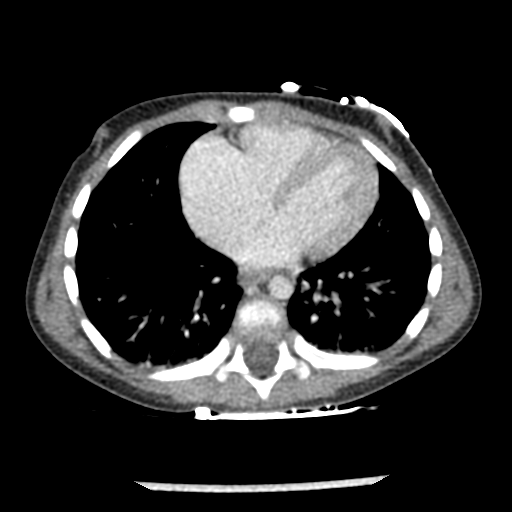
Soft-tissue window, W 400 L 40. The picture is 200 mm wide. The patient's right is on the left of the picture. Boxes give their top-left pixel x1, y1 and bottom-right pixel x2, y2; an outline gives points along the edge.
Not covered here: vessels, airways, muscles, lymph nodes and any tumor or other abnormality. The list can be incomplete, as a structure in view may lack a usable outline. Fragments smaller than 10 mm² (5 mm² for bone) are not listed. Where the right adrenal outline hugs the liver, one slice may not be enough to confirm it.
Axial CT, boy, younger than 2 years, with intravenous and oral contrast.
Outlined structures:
Right lung: outline [187, 122, 201, 122, 210, 127, 188, 145, 179, 161, 177, 192, 181, 214, 198, 241, 230, 262, 235, 269, 234, 282, 240, 293, 229, 326, 210, 349, 164, 359, 149, 353, 132, 357, 115, 349, 86, 312, 76, 274, 78, 233, 90, 196, 109, 171, 147, 135, 164, 126] with a hole [200, 289, 204, 292, 201, 309, 208, 315, 208, 322, 191, 327, 186, 338, 181, 329]
Heart: outline [256, 122, 289, 123, 327, 132, 351, 142, 370, 156, 378, 182, 375, 203, 355, 234, 332, 254, 288, 267, 245, 268, 233, 263, 189, 226, 179, 191, 180, 166, 185, 153, 208, 132]
Spinal canal: x1=242 y1=338 x2=279 y2=374
Esophagus: x1=252 y1=270 x2=273 y2=286
Left lung: outline [381, 167, 389, 171, 411, 196, 427, 235, 429, 272, 423, 300, 403, 331, 386, 345, 372, 343, 345, 348, 339, 344, 321, 344, 307, 338, 291, 324, 288, 305, 297, 292, 306, 294, 306, 300, 314, 308, 309, 316, 312, 324, 320, 318, 321, 306, 329, 302, 333, 305, 332, 312, 337, 317, 341, 315, 343, 304, 339, 293, 335, 289, 327, 289, 314, 271, 348, 244, 374, 212, 380, 199]
Bones: x1=64 y1=227 x2=77 y2=257; x1=64 y1=266 x2=77 y2=303; x1=72 y1=185 x2=90 y2=217; x1=81 y1=319 x2=110 y2=357; outline [136, 131, 140, 133, 139, 138, 114, 164, 108, 166, 108, 162, 117, 148, 132, 133]; outline [224, 338, 229, 343, 229, 351, 222, 362, 211, 373, 184, 380, 160, 380, 151, 377, 156, 372, 170, 370, 202, 359, 212, 352]; outline [282, 342, 285, 343, 287, 350, 295, 360, 296, 365, 295, 367, 286, 369, 282, 372, 270, 388, 269, 393, 265, 398, 262, 398, 257, 390, 244, 377, 244, 375, 238, 371, 227, 371, 225, 373, 226, 376, 223, 380, 219, 380, 217, 378, 216, 375, 220, 368, 222, 366, 225, 366, 232, 360, 238, 345, 242, 349, 243, 362, 248, 369, 248, 374, 251, 377, 262, 381, 274, 376, 276, 374, 274, 368, 278, 362, 280, 353, 279, 346]; x1=229 y1=107 x2=253 y2=121; outline [297, 336, 300, 336, 308, 344, 316, 349, 326, 353, 343, 355, 363, 355, 375, 358, 376, 361, 373, 364, 364, 368, 345, 370, 322, 367, 318, 368, 302, 357, 295, 350, 294, 344]; x1=298 y1=362 x2=309 y2=378; outline [363, 139, 369, 141, 377, 147, 393, 163, 395, 169, 392, 170, 380, 162, 363, 144]; x1=406 y1=308 x2=428 y2=337; x1=413 y1=189 x2=429 y2=219; x1=428 y1=264 x2=441 y2=295; x1=429 y1=228 x2=442 y2=255
Skin surface: outline [192, 92, 298, 92, 341, 104, 356, 104, 381, 115, 408, 138, 425, 161, 451, 209, 479, 273, 481, 304, 464, 337, 440, 357, 373, 393, 335, 407, 305, 411, 216, 413, 204, 406, 184, 412, 163, 411, 111, 393, 62, 364, 32, 329, 25, 304, 32, 261, 60, 185, 96, 130, 109, 118, 147, 100]